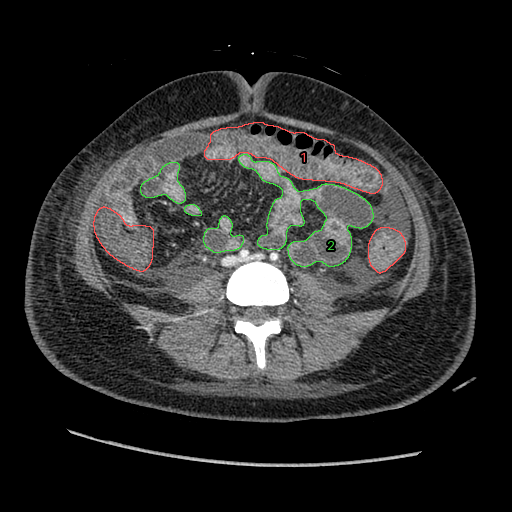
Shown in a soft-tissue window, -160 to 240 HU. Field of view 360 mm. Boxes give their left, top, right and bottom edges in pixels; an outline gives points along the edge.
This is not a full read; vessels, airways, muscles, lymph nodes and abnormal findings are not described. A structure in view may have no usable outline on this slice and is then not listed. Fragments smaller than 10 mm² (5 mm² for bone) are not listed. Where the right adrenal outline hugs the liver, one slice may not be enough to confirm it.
Axial CT, girl aged 12, IV contrast given.
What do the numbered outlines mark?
1: large bowel
2: small bowel
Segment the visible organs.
- Large bowel: outline (103, 206) (119, 214) (127, 225) (145, 225) (153, 229) (152, 259) (145, 270) (139, 271) (120, 262) (110, 255) (99, 242) (94, 232) (93, 221) (97, 210); outline (253, 122) (278, 126) (294, 133) (304, 132) (326, 140) (334, 145) (336, 153) (375, 167) (382, 178) (380, 189) (369, 193) (339, 182) (298, 178) (271, 159) (255, 157) (247, 152) (240, 152) (230, 159) (207, 159) (204, 156) (213, 131); left=368, top=227, right=405, bottom=273
- Small bowel: outline (169, 162) (177, 162) (179, 164) (177, 180) (183, 187) (185, 192) (185, 200) (181, 203) (173, 201) (165, 194) (154, 197) (145, 197) (140, 192) (141, 184) (149, 178) (157, 175) (162, 166); left=184, top=204, right=201, bottom=215; left=203, top=215, right=243, bottom=252; outline (242, 154) (247, 154) (255, 162) (273, 163) (279, 174) (288, 178) (298, 191) (325, 183) (334, 184) (358, 194) (370, 204) (373, 213) (371, 222) (362, 228) (347, 227) (351, 248) (345, 261) (334, 266) (321, 261) (300, 266) (290, 259) (288, 245) (293, 241) (303, 241) (320, 230) (326, 219) (310, 199) (300, 202) (303, 225) (291, 225) (287, 229) (286, 241) (281, 248) (266, 249) (257, 244) (258, 238) (267, 233) (270, 208) (274, 200) (281, 196) (282, 190) (262, 180) (255, 170) (244, 167) (238, 160)
- Bone: left=226, top=263, right=289, bottom=305; outline (238, 320) (248, 321) (255, 326) (260, 326) (266, 321) (278, 321) (280, 326) (279, 332) (272, 333) (266, 337) (264, 343) (265, 364) (262, 368) (258, 366) (255, 348) (251, 340) (244, 333) (237, 332) (235, 330) (235, 325)
- Body surface (skin): outline (212, 70) (235, 72) (250, 80) (273, 72) (289, 72) (326, 82) (379, 115) (439, 177) (463, 222) (475, 276) (475, 323) (471, 344) (457, 370) (444, 384) (410, 405) (372, 415) (283, 423) (226, 421) (149, 409) (108, 397) (65, 376) (41, 352) (26, 318) (24, 282) (34, 225) (50, 187) (65, 166) (92, 139) (141, 98) (178, 78)